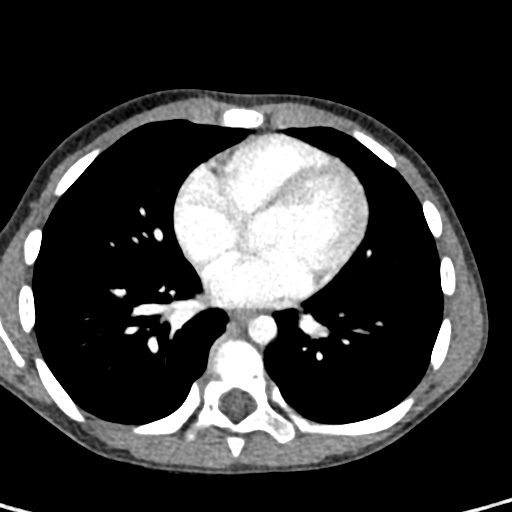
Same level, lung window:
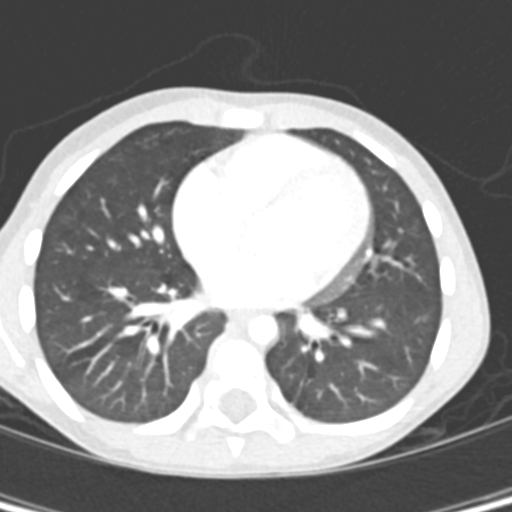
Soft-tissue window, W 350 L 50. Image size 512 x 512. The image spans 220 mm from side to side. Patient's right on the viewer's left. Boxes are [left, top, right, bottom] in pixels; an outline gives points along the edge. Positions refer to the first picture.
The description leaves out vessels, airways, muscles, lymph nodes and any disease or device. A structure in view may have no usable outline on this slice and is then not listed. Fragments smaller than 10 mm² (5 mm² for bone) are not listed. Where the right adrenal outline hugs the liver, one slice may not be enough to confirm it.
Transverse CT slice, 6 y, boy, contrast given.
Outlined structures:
The spinal canal is at outline 233,389 244,390 249,394 253,401 253,406 249,414 240,419 234,419 227,416 221,408 222,397 226,392. Right lung at outline 173,120 233,128 244,133 238,141 193,167 179,184 173,198 173,236 181,255 193,269 199,288 188,297 178,298 178,292 172,287 167,289 163,283 156,291 166,294 167,301 131,303 127,316 152,318 160,327 167,325 168,343 178,330 203,312 222,312 227,319 223,330 207,349 203,370 191,382 185,398 174,410 144,423 113,421 77,403 52,372 36,332 34,269 50,216 86,169 133,130 with a hole 155,225 164,231 161,244 151,235 with a hole 109,287 124,287 128,295 119,300 107,290 with a hole 138,324 143,327 149,325 151,331 158,335 160,351 155,356 145,346 143,330 132,336 119,335 126,325; 68.9 cm². The left lung is at outline 293,128 336,130 392,168 419,203 439,262 441,319 423,374 394,405 356,421 327,423 303,415 284,398 264,361 266,351 280,336 275,317 278,312 293,311 295,328 311,342 327,340 334,333 329,325 314,316 306,303 331,284 344,269 366,239 370,227 370,202 358,174 339,155 290,134 289,130 with a hole 369,245 374,255 362,262 363,253 with a hole 356,325 369,329 372,334 361,336 348,330; 49.5 cm². The heart is at outline 267,134 299,140 346,166 363,192 365,223 359,239 341,266 322,286 303,299 277,307 225,305 212,296 180,245 174,221 176,202 184,182 198,167 238,144; 46.7 cm². The esophagus is at [231, 308, 254, 321]. Bones at outline 1,324 7,337 23,360 23,365 19,366 15,362 5,342 1,337; outline 24,286 27,286 30,289 33,297 34,321 28,331 26,331 22,326 19,315 19,295 20,291; [24, 230, 41, 264]; outline 37,359 41,360 45,364 75,406 82,417 82,420 75,419 68,415 49,394 41,380 36,365; outline 96,150 96,155 73,182 60,194 56,193 57,185 65,173 78,160; outline 194,384 198,388 199,401 192,412 176,430 169,433 159,434 144,434 138,433 134,430 140,426 165,418 175,412 186,400; outline 229,341 244,342 259,355 266,401 291,425 294,433 289,440 280,442 263,429 237,431 213,423 197,425 204,407 206,387 212,381 222,380 216,370 218,362 216,358 222,345 with a hole 232,387 247,391 258,405 254,412 235,425 217,407 219,397; outline 231,109 253,110 261,115 262,120 259,124 248,127 226,125 224,123 224,114; [228, 438, 243, 456]; [273, 387, 285, 407]; outline 409,399 412,401 409,408 397,421 384,429 366,434 351,435 302,430 292,417 295,416 311,426 339,426 360,422 379,416; outline 355,132 359,132 369,137 386,149 395,161 395,165 392,166 380,158 355,136; [423, 201, 441, 236]; outline 446,319 449,321 450,324 450,337 448,348 443,361 437,368 435,368 431,360 432,351 440,328; [440, 257, 455, 294]. Skin surface: outline 171,89 293,94 343,104 374,118 396,133 435,175 455,211 477,265 487,307 487,340 478,364 466,381 438,408 395,441 349,463 311,473 247,477 165,473 123,465 93,453 1,389 1,224 12,213 42,163 73,132 124,102.